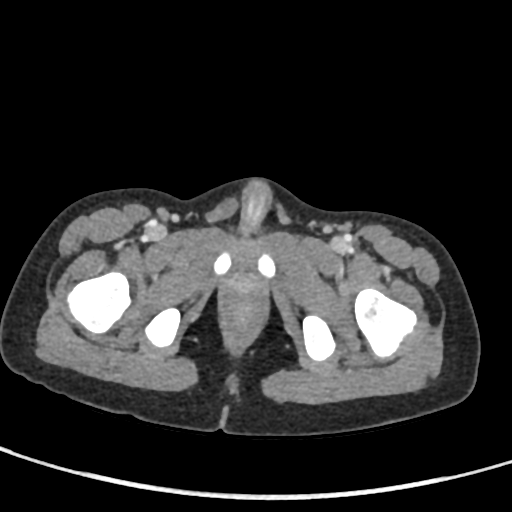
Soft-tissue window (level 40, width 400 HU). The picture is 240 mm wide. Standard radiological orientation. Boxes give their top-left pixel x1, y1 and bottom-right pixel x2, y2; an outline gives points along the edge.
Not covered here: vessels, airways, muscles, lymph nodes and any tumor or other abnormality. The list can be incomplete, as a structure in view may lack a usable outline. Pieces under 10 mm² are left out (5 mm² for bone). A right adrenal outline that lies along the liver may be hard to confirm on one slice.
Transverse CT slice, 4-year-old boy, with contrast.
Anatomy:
Rectum: x1=226 y1=298 x2=259 y2=337; 2.4 cm²
Prostate: x1=228 y1=271 x2=259 y2=294; 1.4 cm²
Right proximal femur: outline [114, 272, 122, 274, 126, 278, 130, 301, 120, 317, 109, 327, 104, 331, 94, 332, 75, 316, 70, 307, 68, 297, 71, 290, 79, 283]; 5.9 cm²
Left proximal femur: outline [365, 289, 374, 290, 382, 294, 409, 309, 415, 315, 415, 323, 412, 330, 405, 333, 395, 350, 387, 355, 380, 355, 374, 350, 356, 319, 356, 299, 358, 294]; 5.9 cm²
Other bones: x1=145 y1=308 x2=179 y2=347; x1=214 y1=253 x2=230 y2=273; x1=258 y1=254 x2=275 y2=276; x1=303 y1=316 x2=335 y2=360
Skin surface: outline [243, 178, 270, 180, 321, 208, 396, 216, 433, 235, 453, 260, 477, 322, 479, 365, 469, 394, 444, 413, 377, 431, 314, 439, 244, 439, 173, 431, 99, 413, 55, 395, 1, 364, 1, 304, 38, 238, 66, 207, 106, 190, 147, 188, 177, 196, 191, 196]